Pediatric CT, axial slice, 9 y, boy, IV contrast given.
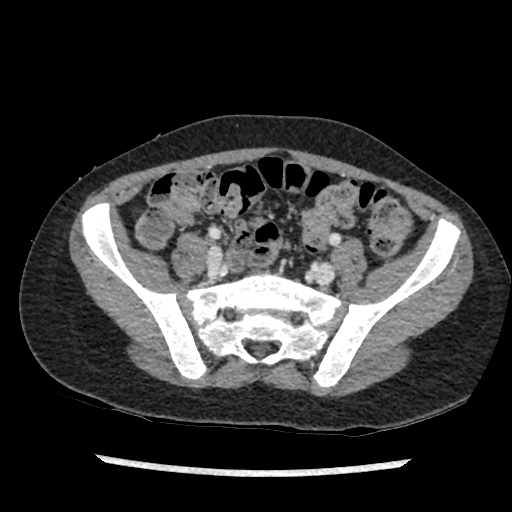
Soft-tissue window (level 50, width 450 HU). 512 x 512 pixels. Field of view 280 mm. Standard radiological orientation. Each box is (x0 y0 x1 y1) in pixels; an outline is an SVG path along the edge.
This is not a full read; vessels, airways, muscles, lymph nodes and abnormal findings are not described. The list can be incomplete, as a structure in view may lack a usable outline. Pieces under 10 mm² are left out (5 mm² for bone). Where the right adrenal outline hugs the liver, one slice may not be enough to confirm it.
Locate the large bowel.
Outline M267 155L324 170L335 183L353 176L386 189L413 215V232L395 254L381 256L370 249V242L364 234L369 212L357 210L353 214L355 225L348 229L332 227L327 236V249L320 256H313L301 241V213L316 204L311 198L268 189L242 217L229 218L219 214L215 190L220 172Z; area 30.5 cm².
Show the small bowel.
Outline M174 170H212L216 174L215 213L212 215L197 213L190 227L178 226L174 230L164 248L148 249L134 236L135 221L147 205L145 199L154 178Z; outline M256 215H265L279 226L283 232L281 248L275 260L266 268L258 271L234 273L226 265L225 252L235 223Z; area 21.2 cm².
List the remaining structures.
- Bone: outline M102 203L109 205L110 226L117 251L134 279L150 291L176 295L175 300L205 366V371L199 377L188 378L180 372L149 308L89 246L83 233L82 215L91 207Z; outline M264 275L277 276L339 300L332 317L313 326L327 335L314 354L303 359L283 357L269 364L262 360L277 353L282 343L278 339L244 337L240 341L243 348L256 360L248 362L234 353L221 355L214 352L200 337L202 326L194 319L193 302L187 297L190 290Z with a hole M225 306L240 309L243 319L231 324L224 322L216 315V310Z with a hole M290 309L307 312L312 323L306 322L298 328L285 323L282 319L284 311Z; outline M440 219L451 223L460 232L445 267L431 281L396 303L376 321L341 377L333 385L321 386L314 375L348 313L350 304H374L393 294L419 265L432 242Z
- Body surface (skin): outline M232 114L312 116L359 128L451 189L480 217L510 266V298L485 367L460 404L402 427L353 429L331 434L276 426L185 425L119 411L64 387L39 364L22 329L20 283L32 242L56 200L95 167L160 134L207 118Z